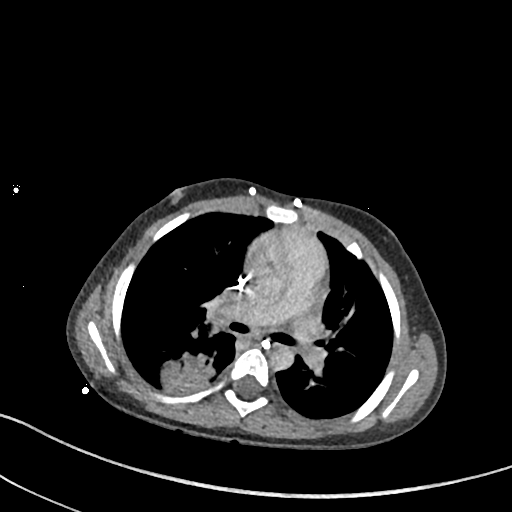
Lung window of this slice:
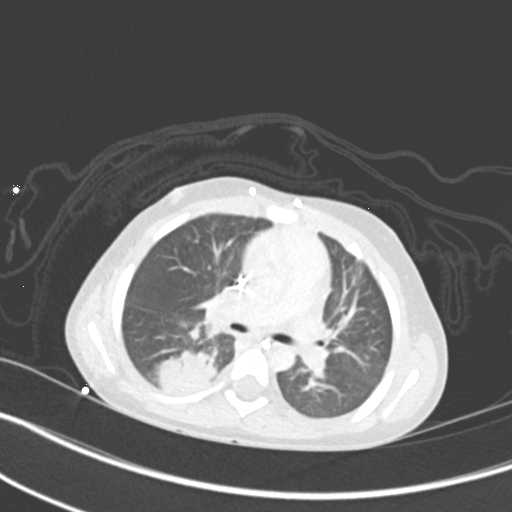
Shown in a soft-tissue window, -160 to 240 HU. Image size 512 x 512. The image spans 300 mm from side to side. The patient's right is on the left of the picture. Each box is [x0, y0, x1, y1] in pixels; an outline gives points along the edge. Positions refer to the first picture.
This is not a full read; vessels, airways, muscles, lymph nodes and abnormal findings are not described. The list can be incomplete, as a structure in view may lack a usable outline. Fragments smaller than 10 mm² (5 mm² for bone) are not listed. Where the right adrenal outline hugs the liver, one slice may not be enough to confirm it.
Transverse CT slice, 3-year-old male, contrast given.
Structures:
Spinal canal: [235, 375, 260, 400]
Right lung: outline 205,214 235,214 265,218 270,222 269,227 257,232 245,246 235,283 226,285 197,306 204,310 204,317 189,332 194,340 200,337 202,325 208,338 220,333 230,334 234,338 233,358 218,370 214,364 218,353 215,347 210,353 185,349 178,357 170,357 159,364 154,384 134,366 124,346 122,313 126,293 148,251 169,232
Left lung: outline 324,235 336,240 366,265 379,285 391,319 391,350 380,381 358,407 334,417 309,417 297,411 282,396 276,375 289,369 299,358 305,365 300,370 310,374 303,390 317,386 330,388 330,385 317,381 324,376 330,353 327,346 347,326 356,310 358,297 353,298 349,311 335,328 326,324 322,315 332,291 332,270 328,250 321,239 with a hole 339,345 354,353 359,360 345,352 335,352 333,350
Heart: outline 283,224 294,224 312,231 321,242 328,260 328,288 320,314 312,328 301,333 245,323 234,316 230,306 230,295 242,272 249,245 259,235
Esophagus: [250, 337, 275, 354]
Bones: outline 90,323 93,323 97,329 101,344 105,352 105,356 111,364 112,369 109,369 103,354 90,335 88,330 88,326; outline 130,266 132,268 132,272 123,298 119,318 119,327 116,330 114,328 112,318 112,303 114,293 116,285 122,273; outline 184,214 187,215 185,220 160,237 157,238 155,236 156,233 165,224; [165, 390, 211, 402]; outline 228,391 231,391 242,402 253,402 260,398 265,399 266,402 262,406 242,415 228,400 226,396 226,393; [232, 349, 267, 384]; [268, 206, 296, 222]; [348, 243, 361, 256]; outline 389,374 392,375 391,382 383,397 368,414 358,420 355,420 354,417 359,409 368,400 385,377; outline 382,276 391,287 399,308 398,333 396,332 394,327 390,307 380,280; outline 413,370 417,372 416,380 402,393 391,410 386,415 384,415 384,411 396,399 406,379
Skin surface: outline 219,178 247,180 295,196 347,204 374,216 395,235 423,284 441,326 446,350 441,393 431,410 414,427 384,443 353,449 261,447 197,437 149,423 114,408 88,386 72,356 66,333 68,315 86,279 121,233 142,212 178,188